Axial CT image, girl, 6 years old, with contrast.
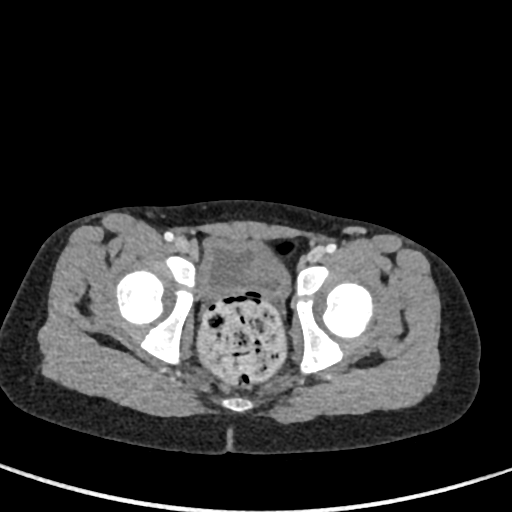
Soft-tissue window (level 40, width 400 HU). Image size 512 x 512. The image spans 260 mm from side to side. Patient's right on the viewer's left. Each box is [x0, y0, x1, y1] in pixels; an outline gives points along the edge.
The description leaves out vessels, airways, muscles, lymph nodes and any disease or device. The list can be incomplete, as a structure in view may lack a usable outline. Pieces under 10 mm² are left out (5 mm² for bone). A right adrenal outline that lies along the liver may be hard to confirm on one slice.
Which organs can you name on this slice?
Large intestine, urinary bladder, rectum, right proximal femur and left proximal femur.
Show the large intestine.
At [268, 239, 296, 260].
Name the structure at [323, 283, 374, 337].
Left proximal femur.
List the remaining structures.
Urinary bladder: outline 207,237 263,243 289,275 288,294 278,297 254,286 208,298 202,297 198,281 203,262 202,245
Rectum: outline 250,290 258,291 281,315 286,335 286,356 268,379 250,389 241,389 216,378 201,365 196,355 196,337 202,315 211,302
Right proximal femur: [117, 271, 162, 323]
Other bones: outline 180,290 190,293 192,301 181,327 178,360 175,363 171,363 153,355 143,348 141,343 151,329 167,319 171,314 177,301 176,293; [166, 256, 194, 287]; [223, 395, 251, 409]; outline 309,300 312,301 311,310 316,325 338,345 342,353 341,358 335,363 313,372 305,372 302,370 301,364 304,354 304,337 296,306 299,301 306,302; [298, 266, 328, 295]
Skin surface: outline 212,200 277,202 361,220 393,230 440,257 459,280 479,333 479,383 466,411 436,431 372,447 319,453 196,457 135,449 64,431 34,419 1,394 1,316 49,236 73,220 109,209